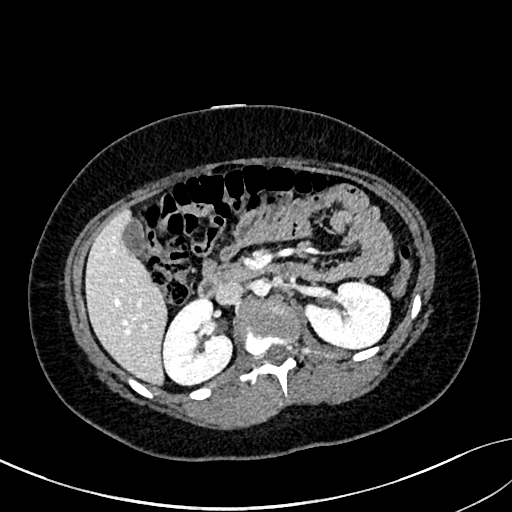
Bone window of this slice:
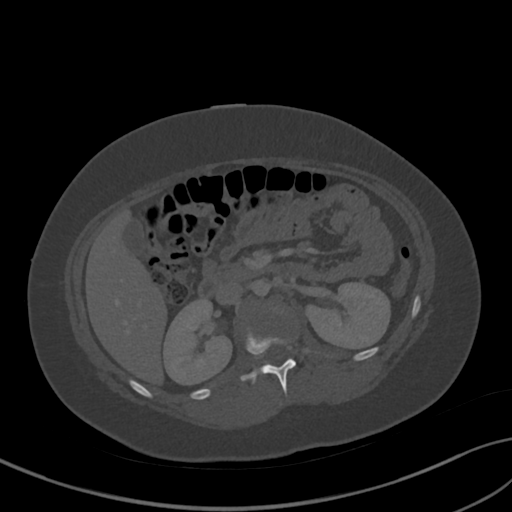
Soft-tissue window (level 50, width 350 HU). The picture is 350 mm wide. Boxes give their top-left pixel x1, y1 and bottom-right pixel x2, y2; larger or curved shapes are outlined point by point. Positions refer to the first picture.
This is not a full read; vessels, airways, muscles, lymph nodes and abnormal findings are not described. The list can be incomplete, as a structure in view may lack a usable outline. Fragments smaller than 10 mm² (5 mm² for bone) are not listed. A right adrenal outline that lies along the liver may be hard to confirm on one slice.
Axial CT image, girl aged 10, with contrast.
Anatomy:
Spinal canal: x1=264 y1=346 x2=289 y2=365. Liver at outline [125, 209, 131, 214, 119, 230, 119, 242, 142, 264, 167, 311, 160, 348, 161, 385, 141, 379, 120, 364, 99, 340, 88, 312, 86, 268, 91, 248, 106, 225]. The gallbladder is at x1=121 y1=217 x2=144 y2=257. Duodenum: outline [233, 267, 245, 268, 248, 270, 258, 270, 267, 267, 268, 270, 253, 279, 244, 282, 226, 279, 218, 285, 213, 294, 209, 297, 204, 297, 198, 294, 198, 287, 202, 280, 212, 274]. The small intestine is at x1=137 y1=203 x2=145 y2=221; outline [164, 192, 167, 192, 171, 196, 175, 208, 169, 211, 165, 217, 163, 225, 164, 239, 160, 250, 157, 252, 149, 252, 147, 254, 146, 229, 154, 231, 158, 228, 160, 224, 163, 214, 161, 197]; outline [337, 184, 355, 186, 373, 206, 379, 208, 380, 219, 391, 234, 395, 252, 393, 264, 385, 275, 323, 282, 297, 276, 284, 277, 270, 270, 272, 264, 285, 261, 308, 262, 319, 270, 326, 270, 360, 252, 356, 243, 340, 245, 339, 237, 330, 228, 330, 217, 340, 206, 337, 202, 309, 218, 309, 236, 248, 245, 229, 260, 221, 262, 211, 273, 202, 275, 200, 258, 190, 248, 185, 213, 197, 217, 213, 215, 225, 221, 226, 226, 210, 254, 216, 259, 222, 247, 232, 239, 239, 217, 284, 199, 321, 194]. The large intestine is at x1=144 y1=202 x2=160 y2=228; outline [248, 164, 321, 172, 328, 177, 328, 184, 315, 193, 295, 193, 231, 217, 184, 211, 181, 217, 190, 256, 190, 294, 184, 303, 171, 305, 152, 278, 146, 261, 164, 248, 166, 220, 178, 209, 171, 192, 173, 186, 189, 176, 223, 174]; x1=389 y1=245 x2=412 y2=300. Right kidney: outline [201, 298, 212, 303, 212, 312, 198, 330, 197, 349, 201, 351, 211, 337, 224, 335, 232, 343, 231, 357, 227, 365, 214, 376, 194, 385, 182, 385, 172, 380, 164, 368, 162, 360, 164, 338, 180, 310, 188, 303]. The left kidney is at outline [346, 282, 363, 282, 375, 286, 385, 292, 390, 301, 391, 313, 387, 329, 377, 342, 366, 348, 343, 348, 322, 339, 304, 313, 304, 307, 308, 303, 341, 309, 344, 306, 337, 295, 337, 288]. The bones are at x1=129 y1=379 x2=152 y2=397; x1=190 y1=388 x2=210 y2=399; outline [288, 358, 294, 360, 295, 365, 287, 371, 285, 393, 277, 376, 272, 373, 258, 373, 255, 377, 254, 382, 252, 382, 252, 380, 249, 378, 243, 381, 240, 379, 242, 375, 249, 374, 266, 363, 275, 366, 280, 366]; outline [249, 333, 251, 333, 256, 339, 271, 337, 283, 341, 281, 343, 272, 342, 263, 352, 255, 355, 246, 348, 246, 341]; x1=354 y1=347 x2=378 y2=360; x1=412 y1=296 x2=420 y2=317. Skin surface: outline [225, 104, 287, 106, 350, 124, 414, 166, 440, 190, 456, 211, 477, 265, 479, 316, 461, 369, 446, 390, 424, 409, 381, 431, 345, 443, 310, 447, 264, 459, 180, 461, 143, 453, 110, 437, 72, 411, 49, 383, 30, 331, 28, 280, 38, 242, 56, 204, 89, 161, 122, 136, 162, 118].